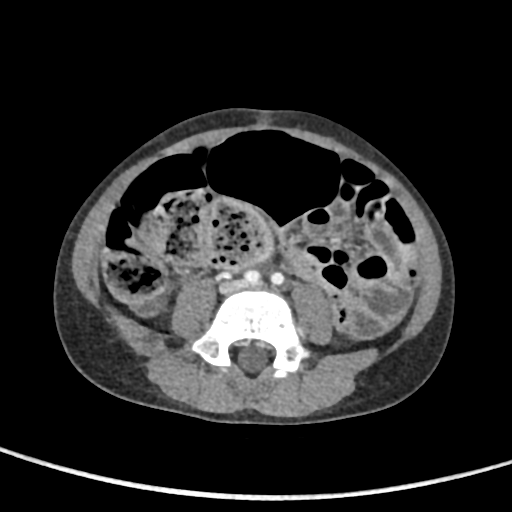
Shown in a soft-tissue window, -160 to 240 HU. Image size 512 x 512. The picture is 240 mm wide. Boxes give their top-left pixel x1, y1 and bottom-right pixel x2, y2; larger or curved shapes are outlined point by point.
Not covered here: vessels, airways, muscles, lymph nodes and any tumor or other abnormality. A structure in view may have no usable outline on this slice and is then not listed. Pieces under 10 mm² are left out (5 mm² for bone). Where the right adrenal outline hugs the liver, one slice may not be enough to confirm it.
Axial CT image, male aged 4, with contrast.
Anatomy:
- Large bowel: outline [262, 128, 284, 130, 332, 148, 339, 154, 341, 175, 336, 198, 293, 222, 287, 236, 288, 242, 302, 252, 316, 274, 340, 297, 349, 315, 347, 332, 343, 333, 334, 326, 324, 290, 296, 276, 286, 267, 273, 230, 270, 255, 252, 267, 226, 269, 183, 265, 158, 256, 168, 270, 173, 288, 155, 315, 146, 318, 134, 313, 111, 293, 102, 271, 106, 221, 111, 209, 120, 205, 127, 184, 144, 167, 162, 156, 210, 144, 235, 132]
- Small bowel: outline [345, 157, 368, 165, 389, 186, 411, 220, 421, 254, 421, 274, 405, 315, 390, 330, 368, 340, 354, 334, 350, 311, 343, 298, 319, 275, 304, 250, 307, 239, 302, 231, 302, 221, 308, 214, 330, 206, 338, 198]
- Bone: outline [244, 292, 271, 293, 286, 303, 298, 344, 306, 353, 300, 358, 295, 370, 287, 371, 282, 377, 275, 376, 277, 369, 273, 363, 276, 349, 269, 342, 258, 338, 245, 337, 233, 341, 227, 348, 230, 361, 227, 366, 210, 363, 192, 348, 209, 330, 223, 303, 230, 296]
- Body surface (skin): outline [229, 108, 308, 112, 346, 127, 393, 163, 435, 215, 453, 263, 455, 296, 452, 324, 436, 367, 402, 401, 373, 413, 324, 423, 217, 423, 119, 398, 89, 381, 70, 361, 56, 328, 53, 289, 60, 247, 80, 206, 118, 164, 161, 132, 191, 117]